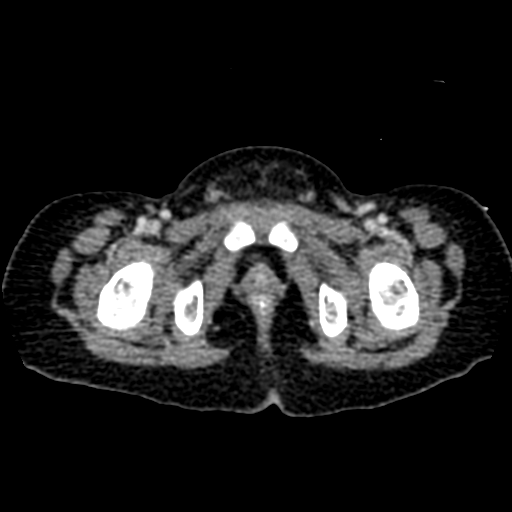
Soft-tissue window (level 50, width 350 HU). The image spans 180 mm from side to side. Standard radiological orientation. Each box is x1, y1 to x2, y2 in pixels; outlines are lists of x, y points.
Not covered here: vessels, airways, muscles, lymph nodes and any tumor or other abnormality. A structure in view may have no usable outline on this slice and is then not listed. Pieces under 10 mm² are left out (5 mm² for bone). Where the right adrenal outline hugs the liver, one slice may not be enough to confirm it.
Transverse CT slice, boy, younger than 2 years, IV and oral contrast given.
Anatomy:
The right proximal femur is at outline [142, 260, 147, 261, 150, 265, 152, 284, 147, 308, 141, 320, 136, 325, 125, 329, 115, 329, 104, 325, 99, 321, 97, 314, 103, 286, 119, 269]. The prostate is at x1=244 y1=262 x2=276 y2=285. Rectum at x1=246 y1=291 x2=276 y2=320. The left proximal femur is at outline [378, 262, 390, 262, 398, 266, 408, 276, 415, 288, 418, 298, 418, 313, 416, 318, 405, 328, 398, 329, 384, 326, 377, 319, 372, 309, 368, 292, 368, 278, 372, 268]. Other bones at outline [196, 281, 201, 284, 202, 288, 202, 321, 199, 329, 194, 334, 188, 335, 184, 333, 176, 324, 174, 301, 180, 291, 186, 289]; x1=224 y1=222 x2=254 y2=250; x1=269 y1=222 x2=297 y2=251; outline [323, 284, 339, 293, 346, 303, 346, 325, 338, 334, 334, 336, 327, 335, 322, 329, 320, 323, 319, 293, 320, 287]. The outer skin contour is at outline [248, 146, 280, 146, 297, 150, 320, 161, 345, 182, 361, 190, 375, 191, 413, 183, 440, 184, 460, 190, 479, 202, 510, 240, 511, 252, 507, 299, 510, 308, 484, 358, 465, 373, 405, 399, 374, 408, 319, 416, 296, 416, 271, 410, 254, 413, 190, 410, 58, 381, 32, 368, 23, 357, 1, 308, 4, 302, 1, 265, 32, 218, 51, 202, 81, 192, 160, 192, 205, 160].